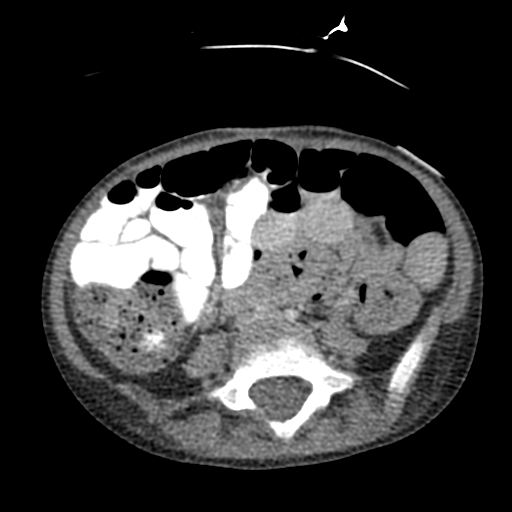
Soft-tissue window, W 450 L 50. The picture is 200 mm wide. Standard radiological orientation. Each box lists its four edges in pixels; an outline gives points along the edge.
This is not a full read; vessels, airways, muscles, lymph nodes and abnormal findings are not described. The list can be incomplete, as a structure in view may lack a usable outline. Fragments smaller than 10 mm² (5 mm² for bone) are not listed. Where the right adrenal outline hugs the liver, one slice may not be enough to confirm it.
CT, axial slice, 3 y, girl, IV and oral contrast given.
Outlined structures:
Small intestine: outline (254, 138) (354, 148) (388, 158) (412, 172) (430, 190) (444, 215) (448, 230) (448, 258) (442, 277) (434, 286) (415, 280) (406, 269) (397, 244) (382, 229) (375, 227) (318, 245) (257, 250) (247, 281) (235, 290) (213, 289) (200, 316) (192, 323) (178, 313) (169, 280) (164, 276) (146, 274) (128, 289) (99, 285) (82, 288) (72, 282) (67, 271) (71, 248) (95, 205) (112, 187) (144, 168) (175, 156) (220, 142)
Large intestine: outline (149, 277) (164, 281) (187, 329) (187, 340) (179, 354) (160, 369) (146, 373) (121, 372) (111, 367) (82, 335) (72, 315) (68, 289) (126, 292); outline (373, 230) (383, 232) (394, 245) (401, 265) (420, 286) (425, 297) (417, 316) (398, 331) (371, 335) (359, 329) (350, 318) (339, 317) (326, 310) (304, 311) (288, 304) (246, 321) (233, 318) (225, 310) (222, 296) (235, 294) (249, 285) (260, 254) (276, 249) (323, 248)
Bones: outline (285, 340) (291, 340) (294, 347) (299, 345) (308, 348) (304, 350) (308, 357) (315, 353) (327, 366) (351, 378) (349, 386) (334, 391) (326, 404) (316, 406) (289, 437) (277, 435) (271, 423) (283, 423) (294, 417) (313, 391) (312, 383) (301, 376) (288, 374) (259, 377) (247, 391) (254, 404) (252, 408) (232, 409) (218, 396) (211, 394) (223, 387) (241, 366) (248, 366) (248, 360) (263, 352) (276, 352); outline (416, 343) (419, 343) (421, 345) (419, 359) (415, 367) (411, 371) (408, 379) (400, 389) (401, 390) (399, 391) (399, 387) (390, 386) (392, 378) (406, 353)
Skin surface: outline (292, 128) (335, 130) (394, 148) (428, 166) (451, 191) (473, 227) (483, 264) (481, 323) (465, 379) (447, 406) (414, 433) (382, 447) (333, 461) (281, 469) (230, 469) (174, 461) (140, 449) (107, 429) (80, 404) (54, 362) (44, 333) (40, 304) (44, 270) (52, 245) (69, 214) (88, 192) (119, 168) (151, 150) (208, 132) (264, 134)